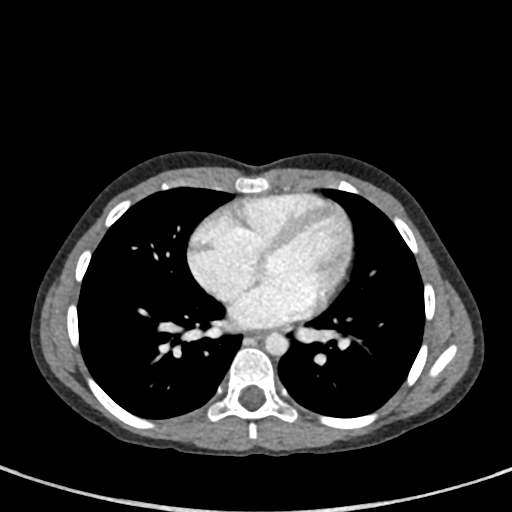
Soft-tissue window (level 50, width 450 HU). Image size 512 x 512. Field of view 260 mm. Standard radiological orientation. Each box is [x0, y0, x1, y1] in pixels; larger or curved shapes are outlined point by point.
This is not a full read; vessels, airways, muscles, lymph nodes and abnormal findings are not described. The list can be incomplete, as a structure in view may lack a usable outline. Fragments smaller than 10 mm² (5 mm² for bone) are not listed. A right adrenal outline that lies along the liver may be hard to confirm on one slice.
CT, axial slice, 6 y, girl, with contrast.
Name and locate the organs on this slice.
| Structure | Location |
|---|---|
| Spinal canal | [238, 385, 265, 411] |
| Right lung | outline 174,188 199,188 230,195 227,201 196,224 185,248 185,261 193,279 220,304 223,312 220,318 210,320 206,327 198,322 187,328 169,320 159,321 156,329 169,333 171,337 157,346 155,359 166,354 179,359 183,343 203,338 215,340 222,336 240,336 241,341 214,393 202,405 170,417 142,417 117,403 91,374 80,346 78,302 92,256 110,227 138,202 |
| Left lung | outline 329,190 362,198 395,227 413,257 423,288 421,341 407,374 378,407 352,417 327,415 299,403 278,371 281,360 294,342 304,346 318,344 321,348 311,361 320,368 326,365 330,352 334,349 345,352 353,343 369,356 374,355 364,343 364,337 339,330 337,326 341,322 335,315 331,318 330,327 318,327 313,323 354,284 360,262 355,221 342,204 326,194 with a hole 373,267 379,271 373,278 366,278 364,275 |
| Heart | outline 289,193 321,196 345,211 352,242 347,271 331,298 313,317 280,327 236,329 230,322 226,305 207,292 190,270 188,243 209,215 234,198 |
| Esophagus | [251, 329, 276, 345] |
| Skeleton | [67, 306, 77, 345]; [75, 251, 90, 280]; outline 90,380 93,381 122,409 136,418 148,422 152,426 147,428 138,428 116,417 96,397 90,387; [106, 201, 129, 225]; outline 247,348 259,350 269,360 275,394 294,409 296,417 293,421 286,421 272,414 255,418 242,418 230,414 214,421 208,416 210,407 217,402 222,402 228,395 230,370 233,362 238,353 with a hole 251,383 259,386 266,396 265,403 254,412 249,412 237,401 240,390; [236, 178, 268, 192]; [321, 415, 375, 428]; [338, 181, 356, 192]; [395, 218, 417, 252]; [408, 345, 427, 384]; [424, 285, 435, 318]; [430, 346, 456, 375] |
| Outer skin contour | outline 182,151 218,154 252,164 299,154 338,154 370,164 401,184 427,216 465,280 479,311 484,341 483,360 475,381 461,400 441,416 365,449 331,455 256,455 236,459 196,457 128,445 66,404 42,375 31,347 32,312 44,275 80,217 112,181 148,159 |